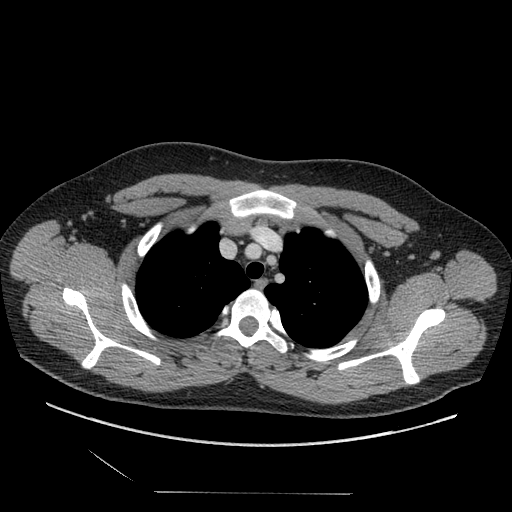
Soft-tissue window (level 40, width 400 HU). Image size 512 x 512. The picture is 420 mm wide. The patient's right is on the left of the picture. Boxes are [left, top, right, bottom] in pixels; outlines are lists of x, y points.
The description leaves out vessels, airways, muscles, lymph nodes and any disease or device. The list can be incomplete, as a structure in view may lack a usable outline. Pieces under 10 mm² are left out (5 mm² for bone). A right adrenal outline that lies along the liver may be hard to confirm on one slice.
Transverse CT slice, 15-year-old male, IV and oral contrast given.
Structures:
Right lung: outline 209,222 217,225 217,249 223,258 236,262 244,273 253,262 258,262 263,270 258,277 248,279 249,286 226,303 207,328 188,337 168,335 155,329 140,310 136,298 138,272 146,255 163,238 173,232 191,236
Spinal canal: [239, 316, 257, 334]
Esophagus: [252, 277, 268, 289]
Thymus: [256, 216, 267, 224]
Left lung: outline 307,228 317,230 327,240 334,240 343,247 359,269 367,291 367,302 357,322 337,342 326,347 310,347 293,339 282,324 279,309 265,293 269,284 282,284 286,280 280,270 286,237
Bones: outline 65,288 78,291 84,297 92,323 102,335 122,346 126,346 155,356 159,359 159,363 156,364 134,351 118,345 105,347 100,352 98,358 92,366 84,366 82,362 96,345 96,339 83,311 76,305 70,305 66,303 64,300 62,295; outline 123,285 125,285 131,292 137,310 148,331 153,337 138,330 129,320 123,304; outline 158,224 160,228 157,237 145,253 143,255 140,255 138,252 138,246 140,241 151,229; [188, 228, 194, 232]; outline 249,290 256,290 261,293 267,302 269,311 275,310 278,313 279,321 284,332 277,329 269,319 267,320 267,325 273,333 284,341 286,347 284,351 278,350 266,339 259,339 251,345 244,346 231,336 218,334 230,324 232,320 232,307 236,300 with a hole 246,315 253,315 259,323 258,329 251,337 245,336 238,328 238,322; [224, 309, 226, 313]; [230, 190, 295, 217]; outline 353,340 355,341 355,343 349,353 345,353 340,356 324,361 319,361 310,357 313,350 326,350 340,346; [331, 232, 335, 236]; outline 429,309 441,309 445,315 438,324 426,328 421,333 412,352 411,364 418,377 418,380 414,383 408,383 404,379 402,365 398,358 393,354 378,355 353,366 343,369 338,368 338,366 343,362 379,354 396,346 409,335 420,314; [365, 262, 379, 301]
Skin surface: outline 158,142 207,144 264,160 340,158 370,162 408,177 484,225 510,252 511,271 510,290 499,332 479,377 415,409 378,417 334,420 245,411 157,409 86,395 39,371 20,353 8,318 1,290 2,234 20,213 55,186 124,152